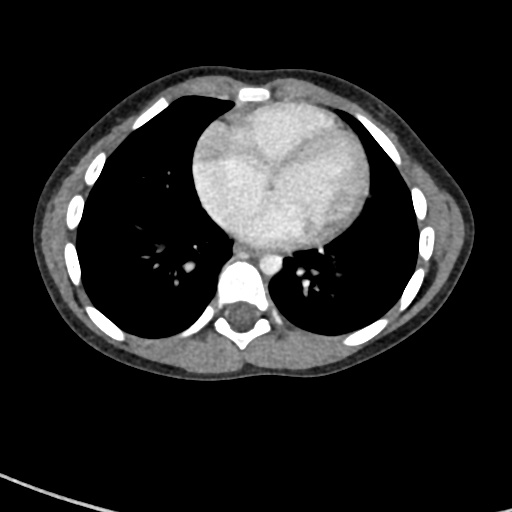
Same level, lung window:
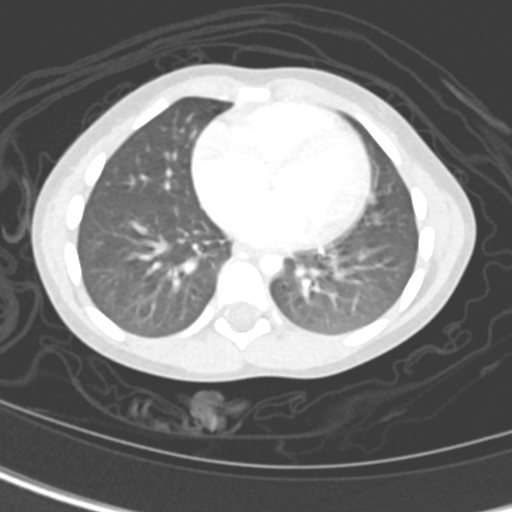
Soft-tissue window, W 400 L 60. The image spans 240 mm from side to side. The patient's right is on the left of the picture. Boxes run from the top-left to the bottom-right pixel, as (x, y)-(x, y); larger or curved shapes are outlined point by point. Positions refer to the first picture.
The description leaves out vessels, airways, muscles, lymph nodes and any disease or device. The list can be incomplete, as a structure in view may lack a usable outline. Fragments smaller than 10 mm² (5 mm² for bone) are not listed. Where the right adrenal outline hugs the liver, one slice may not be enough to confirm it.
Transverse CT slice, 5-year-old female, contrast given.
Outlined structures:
| Label | Position |
|---|---|
| Spinal canal | (227, 301)-(257, 330) |
| Right lung | outline (185, 96) (214, 98) (231, 104) (201, 130) (191, 151) (191, 180) (199, 206) (231, 243) (231, 254) (217, 271) (211, 298) (192, 323) (168, 335) (145, 337) (123, 329) (94, 304) (82, 280) (78, 229) (84, 207) (106, 161) (131, 134) with a hole (161, 238) (168, 244) (167, 250) (151, 260) (138, 257) (140, 253) (150, 253) (154, 249) (148, 243) (150, 241) with a hole (193, 243) (203, 254) (190, 274) (179, 272) (180, 287) (175, 292) (167, 271) (197, 256) (191, 247) |
| Left lung | outline (344, 116) (356, 120) (369, 133) (393, 163) (409, 192) (417, 228) (417, 253) (413, 271) (389, 308) (374, 320) (354, 329) (322, 333) (291, 321) (272, 298) (270, 283) (284, 271) (286, 259) (295, 260) (297, 255) (305, 252) (328, 257) (327, 264) (336, 280) (343, 280) (348, 273) (338, 267) (338, 254) (332, 248) (334, 242) (360, 219) (367, 204) (374, 200) (374, 193) (370, 158) (359, 133) with a hole (297, 263) (323, 272) (316, 280) (324, 291) (312, 291) (308, 302) (300, 293) (299, 283) (293, 274) |
| Heart | outline (273, 101) (302, 102) (331, 112) (350, 127) (363, 149) (369, 172) (365, 199) (347, 228) (321, 245) (268, 249) (248, 244) (219, 226) (205, 210) (198, 195) (192, 164) (204, 130) (228, 112) |
| Esophagus | (233, 243)-(259, 257) |
| Skeleton | (64, 243)-(80, 284); (66, 196)-(83, 228); (85, 153)-(105, 184); outline (87, 307) (94, 308) (107, 318) (120, 330) (123, 335) (123, 338) (117, 340) (100, 329) (89, 316) (86, 310); outline (161, 98) (163, 98) (166, 101) (167, 105) (141, 125) (135, 128) (133, 127) (136, 120); outline (209, 306) (213, 310) (211, 317) (198, 330) (188, 335) (183, 335) (183, 333) (198, 320); outline (219, 318) (223, 318) (230, 329) (236, 333) (248, 332) (254, 327) (260, 319) (264, 319) (267, 321) (269, 329) (266, 332) (250, 340) (245, 347) (241, 349) (232, 339) (220, 333) (216, 329) (215, 323); (218, 263)-(268, 310); (239, 88)-(268, 101); outline (382, 319) (386, 320) (385, 325) (380, 331) (368, 340) (356, 345) (348, 345) (344, 342) (350, 335); outline (358, 114) (370, 121) (389, 139) (398, 153) (400, 159) (399, 163) (396, 163) (384, 150) (358, 118); outline (419, 269) (423, 270) (423, 278) (419, 288) (411, 301) (403, 309) (401, 309) (401, 298) (404, 290) (414, 273); (412, 188)-(426, 219); (419, 227)-(434, 259) |
| Outer skin contour | outline (197, 66) (258, 70) (296, 68) (324, 72) (369, 92) (396, 112) (414, 131) (461, 189) (471, 211) (474, 229) (471, 250) (457, 282) (443, 304) (422, 326) (381, 353) (333, 373) (309, 377) (258, 375) (193, 380) (160, 375) (122, 363) (91, 346) (67, 324) (46, 289) (34, 252) (34, 215) (47, 180) (74, 143) (116, 104) (163, 76) |